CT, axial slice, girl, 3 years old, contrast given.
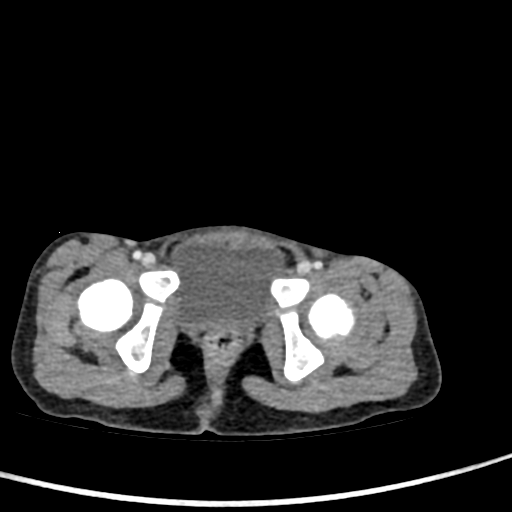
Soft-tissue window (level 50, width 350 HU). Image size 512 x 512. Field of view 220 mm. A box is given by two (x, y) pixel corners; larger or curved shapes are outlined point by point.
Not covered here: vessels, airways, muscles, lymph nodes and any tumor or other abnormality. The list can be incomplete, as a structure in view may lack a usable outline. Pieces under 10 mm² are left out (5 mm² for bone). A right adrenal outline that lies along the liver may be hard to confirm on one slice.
Outlined structures:
- Urinary bladder: outline (185, 242) (228, 246) (265, 244) (278, 249) (283, 256) (283, 264) (271, 282) (266, 313) (248, 322) (179, 325) (174, 313) (180, 280) (174, 267) (173, 253) (178, 245)
- Rectum: outline (225, 329) (236, 330) (241, 335) (242, 341) (235, 352) (228, 358) (222, 361) (215, 361) (209, 356) (206, 350) (205, 339) (209, 334)
- Uterus and cervix: (205, 324)-(229, 330)
- Right proximal femur: outline (109, 279) (117, 280) (127, 288) (132, 300) (131, 312) (127, 320) (117, 328) (109, 330) (95, 329) (82, 320) (79, 310) (79, 299) (88, 287)
- Left femoral head: outline (327, 294) (334, 294) (340, 297) (351, 310) (354, 324) (348, 333) (337, 333) (331, 337) (323, 337) (317, 333) (312, 326) (309, 319) (309, 311) (318, 299)
- Other bones: outline (147, 303) (159, 306) (162, 309) (155, 327) (149, 365) (144, 371) (135, 372) (123, 361) (116, 349) (116, 344) (121, 337) (139, 322); outline (168, 270) (176, 274) (179, 282) (177, 287) (162, 302) (150, 297) (142, 289) (139, 279) (141, 275) (146, 272); outline (293, 278) (304, 279) (309, 285) (308, 290) (303, 298) (297, 303) (282, 307) (271, 291) (272, 284) (277, 279); outline (292, 311) (297, 314) (297, 324) (302, 335) (321, 353) (323, 357) (323, 362) (320, 365) (295, 381) (288, 379) (284, 373) (286, 342) (284, 328) (280, 318) (281, 315)
- Skin surface: outline (210, 225) (239, 225) (264, 230) (322, 248) (368, 257) (400, 273) (414, 287) (425, 310) (440, 366) (440, 381) (435, 394) (414, 409) (348, 427) (299, 437) (257, 439) (137, 433) (57, 417) (36, 406) (15, 375) (11, 349) (28, 277) (40, 254) (55, 240) (76, 232) (150, 238)